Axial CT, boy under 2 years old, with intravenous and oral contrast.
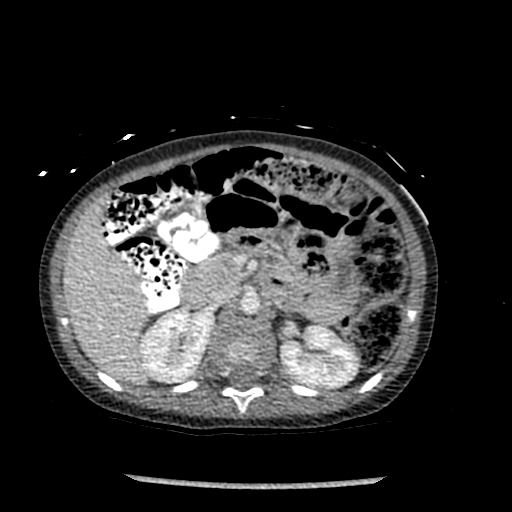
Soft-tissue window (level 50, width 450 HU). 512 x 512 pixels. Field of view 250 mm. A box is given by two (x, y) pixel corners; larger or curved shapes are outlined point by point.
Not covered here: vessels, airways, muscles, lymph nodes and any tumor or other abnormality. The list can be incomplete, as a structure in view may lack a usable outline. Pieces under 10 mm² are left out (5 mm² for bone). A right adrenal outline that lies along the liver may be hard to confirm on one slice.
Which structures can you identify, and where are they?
The vertebral canal is at outline (239, 361) (247, 362) (253, 365) (258, 374) (258, 378) (255, 385) (252, 388) (244, 391) (234, 389) (229, 385) (226, 379) (226, 373) (229, 367). Liver at outline (98, 197) (102, 198) (95, 219) (99, 237) (109, 254) (132, 278) (147, 316) (137, 340) (137, 358) (147, 378) (147, 383) (140, 387) (112, 377) (88, 358) (74, 335) (65, 305) (62, 276) (68, 246) (80, 216); area 22.4 cm². Pancreas at (215, 249)-(240, 273). The duodenum is at outline (207, 260) (215, 261) (230, 275) (235, 275) (246, 270) (251, 273) (251, 276) (245, 280) (236, 279) (217, 285) (209, 292) (207, 300) (201, 306) (188, 306) (182, 301) (182, 287) (184, 279) (194, 267); outline (269, 261) (282, 262) (290, 270) (288, 288) (283, 294) (277, 297) (266, 297) (260, 294) (255, 286) (255, 275) (257, 270) (263, 264); area 6.4 cm². The small bowel is at outline (240, 177) (249, 178) (272, 192) (293, 194) (340, 212) (367, 198) (362, 212) (368, 219) (367, 223) (351, 260) (351, 265) (361, 275) (359, 296) (355, 307) (332, 325) (311, 321) (294, 312) (284, 313) (273, 303) (272, 300) (285, 295) (290, 288) (292, 270) (285, 261) (254, 257) (228, 246) (192, 263) (160, 236) (149, 231) (153, 225) (191, 202) (204, 202) (224, 194); area 38.5 cm². Large bowel: outline (238, 145) (270, 148) (347, 174) (376, 192) (393, 210) (403, 237) (409, 269) (404, 293) (406, 315) (399, 343) (378, 370) (361, 373) (358, 356) (335, 329) (338, 322) (356, 308) (362, 292) (363, 275) (353, 260) (368, 226) (369, 218) (364, 213) (369, 200) (366, 196) (342, 211) (294, 193) (273, 191) (255, 179) (241, 175) (224, 192) (206, 200) (186, 203) (145, 230) (160, 238) (191, 266) (181, 281) (180, 304) (151, 317) (148, 315) (132, 274) (110, 252) (100, 235) (97, 217) (104, 194) (128, 180); area 55.2 cm². Right kidney: outline (179, 307) (187, 308) (193, 313) (208, 310) (213, 314) (215, 324) (201, 359) (188, 379) (178, 383) (155, 381) (144, 371) (139, 342) (144, 331) (156, 319); area 10.3 cm². Left kidney: outline (312, 324) (323, 326) (335, 333) (357, 358) (357, 372) (354, 378) (345, 385) (332, 390) (317, 389) (297, 383) (284, 372) (279, 357) (280, 343) (285, 339) (303, 343) (304, 329); area 9.0 cm². Bone at (98, 372)-(121, 390); (173, 381)-(197, 392); outline (253, 387) (260, 388) (263, 394) (252, 398) (247, 403) (244, 411) (241, 411) (239, 409) (237, 403) (231, 396) (224, 395) (222, 393) (226, 388) (232, 388) (240, 392) (244, 392); (292, 385)-(317, 395); (360, 374)-(381, 392); (408, 311)-(415, 318). The body surface (skin) is at outline (233, 129) (308, 134) (353, 148) (389, 172) (423, 212) (437, 260) (438, 287) (433, 328) (417, 370) (402, 391) (382, 409) (350, 421) (311, 429) (191, 429) (145, 421) (100, 407) (75, 387) (58, 363) (42, 319) (39, 270) (46, 238) (62, 208) (85, 182) (123, 156) (176, 137).